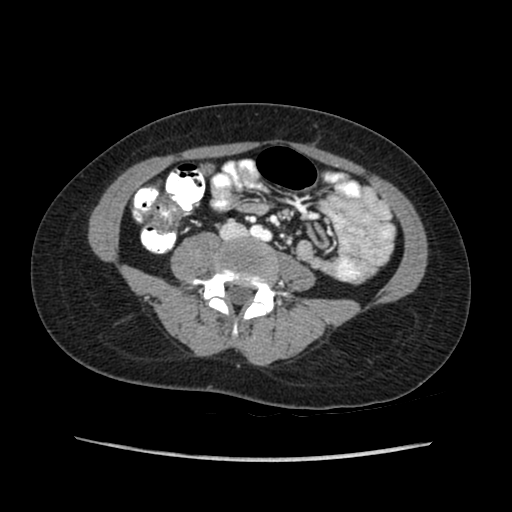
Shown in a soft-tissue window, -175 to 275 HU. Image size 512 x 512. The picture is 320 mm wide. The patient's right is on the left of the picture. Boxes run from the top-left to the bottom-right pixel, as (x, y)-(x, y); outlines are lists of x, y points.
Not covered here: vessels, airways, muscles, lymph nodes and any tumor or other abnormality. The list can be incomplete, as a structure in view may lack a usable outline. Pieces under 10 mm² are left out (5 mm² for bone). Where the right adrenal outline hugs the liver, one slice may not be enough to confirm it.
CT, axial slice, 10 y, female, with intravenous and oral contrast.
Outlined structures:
[{"structure": "large intestine", "location": ["outline (180, 162) (211, 162) (216, 168) (207, 175) (204, 192) (196, 208) (179, 220) (174, 246) (165, 253) (151, 253) (144, 247) (140, 238) (143, 227) (131, 215) (132, 202) (140, 187) (151, 184) (158, 178) (164, 179)", "(254, 144)-(319, 192)", "(305, 221)-(329, 249)"]},
{"structure": "small intestine", "location": ["(210, 159)-(271, 216)", "outline (323, 171) (343, 172) (359, 184) (370, 186) (377, 197) (387, 203) (392, 214) (395, 237) (390, 259) (360, 284) (335, 279) (302, 261) (297, 254) (298, 242) (309, 240) (315, 257) (327, 260) (338, 255) (332, 220) (316, 207) (320, 199) (334, 191) (333, 185) (322, 180)"]},
{"structure": "skeleton", "location": ["outline (224, 270) (228, 270) (238, 276) (237, 278) (227, 280) (223, 283) (224, 296) (220, 299) (227, 306) (227, 313) (224, 313) (211, 307) (209, 305) (210, 300) (206, 299) (203, 294) (205, 285) (200, 282) (193, 282) (194, 280) (210, 280) (216, 274) (223, 273)", "outline (254, 277) (257, 277) (259, 281) (267, 284) (274, 293) (272, 297) (273, 307) (263, 315) (246, 319) (244, 317) (245, 311) (252, 303) (258, 290) (258, 288) (251, 282) (252, 278)"]},
{"structure": "outer skin contour", "location": ["outline (236, 102) (300, 106) (334, 114) (369, 128) (410, 156) (441, 195) (457, 225) (467, 255) (471, 281) (469, 311) (463, 332) (451, 354) (407, 395) (363, 407) (293, 410) (220, 393) (137, 385) (85, 367) (66, 353) (46, 330) (32, 294) (30, 261) (40, 222) (57, 195) (94, 159) (135, 130) (184, 110)"]}]